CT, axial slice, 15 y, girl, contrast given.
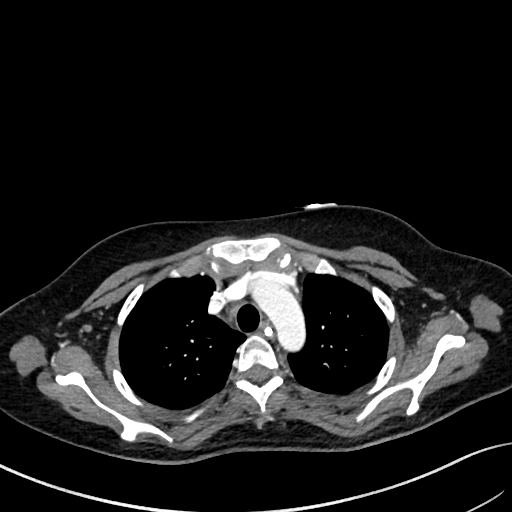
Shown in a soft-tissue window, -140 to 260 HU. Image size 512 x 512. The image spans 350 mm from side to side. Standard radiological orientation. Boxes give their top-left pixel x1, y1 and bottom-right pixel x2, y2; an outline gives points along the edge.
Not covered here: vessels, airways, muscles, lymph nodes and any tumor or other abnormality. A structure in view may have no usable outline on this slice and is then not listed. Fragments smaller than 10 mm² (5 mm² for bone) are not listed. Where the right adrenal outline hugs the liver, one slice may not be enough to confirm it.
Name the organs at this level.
Right lung, spinal canal, esophagus and left lung.
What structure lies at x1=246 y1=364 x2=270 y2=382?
Spinal canal.
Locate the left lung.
Outline [309, 273, 340, 276, 361, 286, 371, 295, 388, 325, 384, 363, 370, 382, 348, 394, 326, 394, 300, 384, 288, 363, 288, 355, 298, 351, 306, 338, 301, 300, 302, 282].
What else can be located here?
Right lung: outline [197, 274, 208, 276, 215, 285, 207, 305, 210, 314, 232, 324, 239, 309, 249, 304, 257, 310, 259, 322, 236, 349, 227, 380, 219, 391, 192, 407, 168, 409, 146, 401, 128, 384, 120, 366, 119, 337, 126, 318, 147, 290, 166, 278]
Esophagus: x1=258 y1=320 x2=276 y2=339
Bones: outline [74, 371, 81, 375, 92, 394, 102, 404, 131, 420, 149, 424, 157, 428, 171, 438, 171, 441, 157, 433, 150, 431, 139, 431, 132, 440, 124, 439, 121, 436, 124, 430, 124, 426, 112, 413, 100, 407, 80, 386, 75, 384, 61, 385, 55, 379, 57, 375, 64, 376]; outline [114, 370, 117, 370, 122, 375, 132, 394, 140, 403, 139, 404, 131, 402, 117, 388, 113, 378]; outline [139, 285, 143, 286, 140, 295, 125, 316, 122, 323, 118, 323, 118, 316, 122, 307, 130, 294]; x1=212 y1=238 x2=279 y2=262; x1=212 y1=263 x2=217 y2=271; outline [275, 376, 279, 376, 282, 379, 282, 382, 267, 397, 265, 401, 264, 411, 262, 411, 260, 405, 252, 395, 236, 385, 236, 382, 240, 380, 245, 380, 252, 385, 260, 388]; x1=238 y1=336 x2=277 y2=371; x1=280 y1=253 x2=290 y2=267; x1=315 y1=260 x2=335 y2=273; outline [446, 334, 461, 336, 465, 341, 464, 344, 460, 347, 452, 347, 447, 349, 440, 356, 435, 371, 426, 381, 417, 397, 418, 408, 413, 413, 407, 413, 407, 409, 413, 397, 413, 390, 409, 387, 403, 387, 380, 400, 375, 407, 363, 418, 359, 420, 357, 419, 366, 406, 384, 390, 407, 382, 419, 375, 429, 365, 437, 343]; outline [393, 357, 395, 359, 395, 363, 389, 379, 379, 389, 369, 393, 376, 384, 378, 375, 382, 368, 387, 361]; outline [373, 288, 377, 288, 380, 290, 390, 300, 394, 311, 392, 320, 390, 320, 387, 317, 374, 299, 372, 292]
Skin surface: outline [321, 203, 364, 206, 387, 212, 446, 250, 479, 258, 508, 270, 511, 273, 511, 388, 425, 429, 362, 449, 333, 452, 238, 451, 180, 465, 129, 461, 76, 447, 36, 431, 0, 410, 1, 310, 48, 284, 99, 241, 121, 230, 153, 222, 257, 218]